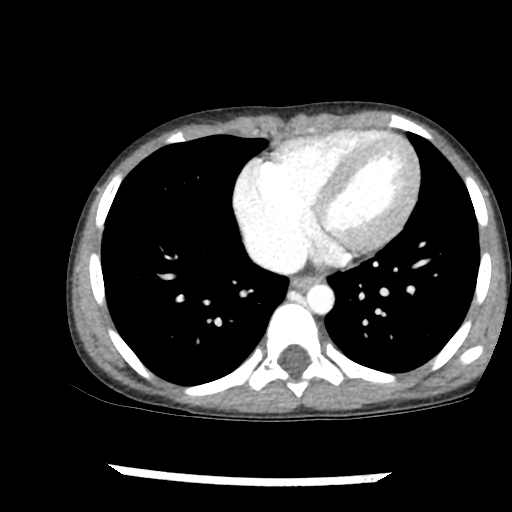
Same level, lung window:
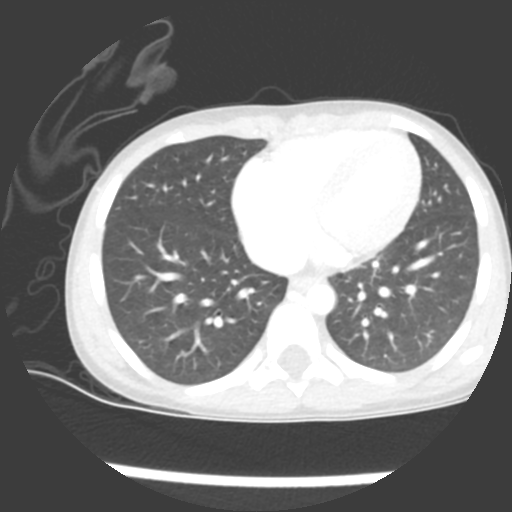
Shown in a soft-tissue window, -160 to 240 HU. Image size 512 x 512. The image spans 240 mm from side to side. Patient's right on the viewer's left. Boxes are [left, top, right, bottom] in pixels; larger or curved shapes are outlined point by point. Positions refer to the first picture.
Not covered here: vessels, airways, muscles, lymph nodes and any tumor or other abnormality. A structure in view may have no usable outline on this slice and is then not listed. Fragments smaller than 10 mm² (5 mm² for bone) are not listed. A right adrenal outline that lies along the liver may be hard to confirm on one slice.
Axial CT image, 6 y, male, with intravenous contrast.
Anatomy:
Spinal canal: [277, 344, 311, 374]. The right lung is at outline 209,136 234,136 247,140 261,138 266,142 235,176 231,188 231,211 247,257 261,269 284,276 287,286 283,298 271,311 259,340 236,367 216,379 185,385 155,373 120,334 106,297 102,241 106,219 119,188 143,160 165,146 with a hole 159,243 167,253 172,255 175,252 180,260 165,260 157,247 with a hole 153,271 173,271 180,276 166,282 159,280 with a hole 243,287 252,287 255,291 247,298 239,298 237,293 with a hole 179,293 184,293 187,299 175,304 173,297 with a hole 216,315 224,320 220,328 205,322 206,317. The left lung is at outline 411,133 426,140 463,183 477,225 479,262 467,310 442,347 416,367 405,371 383,371 351,359 328,332 326,317 337,301 329,278 339,272 360,268 368,261 375,271 380,266 378,254 404,229 412,215 420,199 422,168 409,137 with a hole 430,255 434,258 426,266 408,269 421,257 with a hole 360,281 366,292 366,298 361,302 357,300 with a hole 409,283 416,286 412,298 403,289 with a hole 382,285 391,292 386,298 377,292 with a hole 376,306 388,315 385,318 377,316 373,312. Heart: outline 343,129 392,131 412,147 419,167 419,188 402,226 375,249 346,251 337,267 308,259 295,273 282,274 257,264 244,245 234,210 233,194 240,173 250,160 262,158 285,140. Esophagus: [291, 277, 315, 293]. Bones: [89, 254, 103, 303]; outline 116,176 120,178 119,184 105,218 101,225 99,226 96,223 96,214 100,198 108,184; outline 110,331 114,332 119,336 133,352 148,374 147,377 140,374 125,360 113,344 109,334; [168, 132, 183, 141]; outline 286,304 296,304 310,313 317,330 321,355 343,378 337,385 322,377 303,377 303,373 312,362 311,356 300,344 290,343 279,353 276,360 287,374 285,379 270,380 258,390 249,384 248,378 241,384 212,394 190,395 186,392 189,388 232,373 259,349 261,358 252,369 253,373 268,356 268,329 272,318 275,312; [288, 381, 307, 396]; outline 328,344 330,344 335,350 349,360 361,366 388,374 393,377 393,380 390,382 372,382 365,380 361,377 348,376 338,364 327,354; [389, 115, 430, 137]; outline 467,322 469,322 470,327 462,343 445,363 438,368 434,369 434,362 438,355 451,338; [461, 346, 482, 363]; outline 467,178 471,178 475,182 484,199 487,212 487,222 484,225 482,225 479,222 476,216 466,182; [476, 254, 491, 302]. The skin surface is at outline 332,101 391,104 426,118 463,147 495,198 510,234 510,302 491,354 472,389 461,399 446,405 390,415 305,421 238,421 198,417 143,403 101,382 84,364 72,340 66,279 78,221 106,170 144,135 195,112 238,106 289,106.